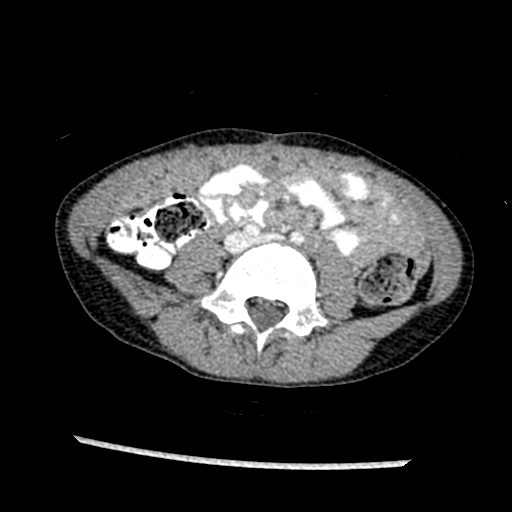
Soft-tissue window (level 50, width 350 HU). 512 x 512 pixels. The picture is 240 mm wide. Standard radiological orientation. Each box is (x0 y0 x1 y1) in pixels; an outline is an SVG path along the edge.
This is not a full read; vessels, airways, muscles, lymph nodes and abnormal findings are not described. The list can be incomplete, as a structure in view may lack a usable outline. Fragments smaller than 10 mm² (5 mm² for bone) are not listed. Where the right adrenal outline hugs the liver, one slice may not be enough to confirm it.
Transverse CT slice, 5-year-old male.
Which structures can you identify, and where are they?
[{"structure": "large bowel", "location": ["outline M162 179L192 183L197 199L209 216L210 226L202 235L186 242L176 252L171 264L160 270L140 264L133 254L111 249L105 228L111 215L125 200L144 186Z", "outline M416 233L427 242L431 256L426 270L407 299L394 305L368 306L363 304L356 292V271L369 268L397 240Z"], "area": "area 22.1 cm²"},
{"structure": "small bowel", "location": ["outline M239 163L321 166L361 174L383 184L403 199L414 212L421 231L395 237L362 268L351 264L323 236L301 228L280 232L248 222L214 240L208 235L212 217L195 190L209 174Z"], "area": "area 31.2 cm²"},
{"structure": "bone", "location": ["outline M277 243L291 248L309 264L315 280L316 309L326 320L325 324L313 326L305 335H297L284 326L277 327L289 312V306L280 299L257 295L248 297L243 303L255 328L244 321L223 322L202 305V300L216 291L237 259L251 250Z", "(232 324 243 332)", "(257 328 272 350)"]},
{"structure": "body surface (skin)", "location": ["outline M214 128L328 134L376 154L427 186L461 223L473 253L471 289L452 325L420 354L399 367L352 383L320 387H264L205 379L133 347L101 327L78 301L60 262L55 220L63 199L81 181L117 160L186 134Z"]}]